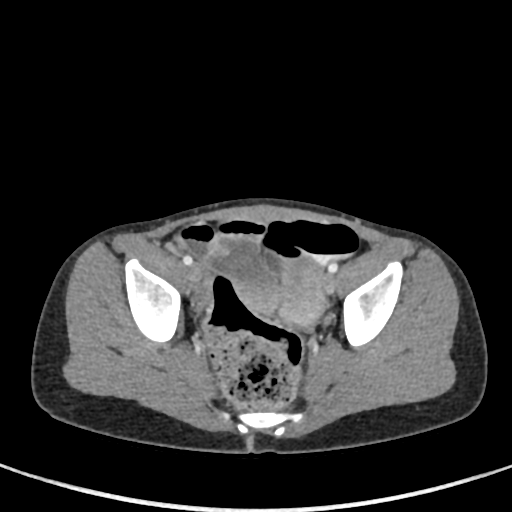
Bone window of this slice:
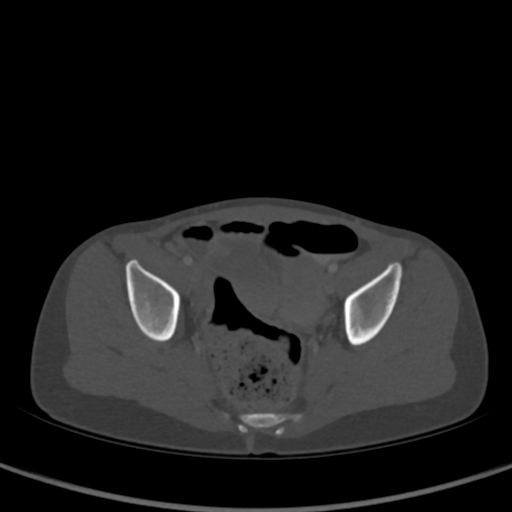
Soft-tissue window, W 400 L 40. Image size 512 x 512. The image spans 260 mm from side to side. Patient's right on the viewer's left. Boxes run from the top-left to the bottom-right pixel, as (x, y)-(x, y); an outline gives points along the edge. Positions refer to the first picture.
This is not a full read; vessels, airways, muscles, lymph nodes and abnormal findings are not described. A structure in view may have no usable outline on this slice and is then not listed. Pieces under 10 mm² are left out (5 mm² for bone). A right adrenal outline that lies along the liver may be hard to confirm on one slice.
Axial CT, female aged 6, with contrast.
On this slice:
[{"structure": "small intestine", "location": ["outline (236, 218) (339, 221) (359, 234) (361, 242) (355, 253) (342, 259) (332, 259) (323, 267) (326, 304) (312, 330) (298, 327) (277, 314) (260, 313) (248, 304) (228, 274) (209, 269) (176, 244) (175, 234) (186, 224) (210, 224)"]},
{"structure": "rectum", "location": ["outline (216, 274) (228, 276) (255, 313) (300, 336) (304, 358) (295, 394) (285, 406) (269, 410) (244, 409) (223, 398) (202, 330) (211, 306) (211, 281)"]},
{"structure": "bones", "location": ["outline (132, 260) (137, 261) (144, 269) (167, 282) (179, 295) (177, 324) (173, 334) (164, 341) (156, 341) (145, 335) (132, 314) (126, 288) (126, 266)", "(243, 413)-(284, 427)", "outline (394, 262) (401, 267) (401, 278) (393, 309) (385, 324) (374, 337) (365, 343) (354, 345) (349, 341) (344, 327) (344, 302) (349, 294)"]},
{"structure": "skin surface", "location": ["outline (245, 198) (276, 198) (322, 206) (349, 217) (416, 233) (449, 255) (469, 283) (487, 348) (486, 384) (474, 410) (459, 421) (417, 435) (363, 447) (302, 455) (224, 455) (157, 447) (86, 431) (46, 413) (32, 391) (32, 349) (50, 286) (71, 253) (89, 238) (114, 226)"]}]